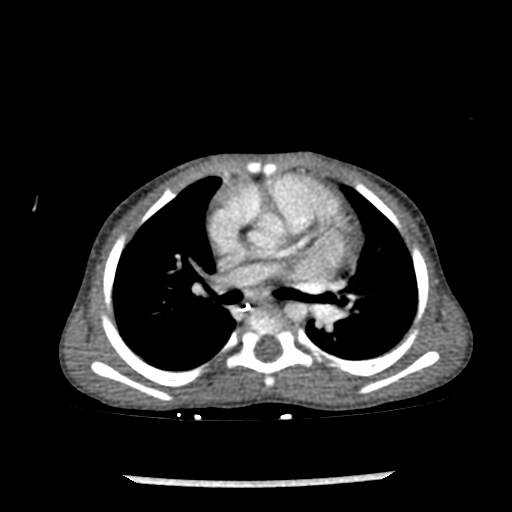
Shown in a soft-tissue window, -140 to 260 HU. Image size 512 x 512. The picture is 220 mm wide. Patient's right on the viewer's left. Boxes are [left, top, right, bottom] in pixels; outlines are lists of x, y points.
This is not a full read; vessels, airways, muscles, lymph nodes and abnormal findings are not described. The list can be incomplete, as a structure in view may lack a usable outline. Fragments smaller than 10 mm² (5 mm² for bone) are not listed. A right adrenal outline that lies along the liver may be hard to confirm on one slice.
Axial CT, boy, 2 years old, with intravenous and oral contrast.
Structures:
Right lung: outline 208,176 215,176 221,181 209,200 204,222 215,268 208,273 188,258 202,279 191,285 191,293 208,298 212,293 221,296 233,290 239,291 241,298 237,302 223,306 235,321 235,326 223,346 203,363 189,369 162,369 136,353 120,334 112,297 116,269 124,249 139,228 186,187
Heart: outline 282,175 312,177 338,190 359,224 362,233 359,250 343,271 321,281 305,285 270,283 254,286 242,283 226,272 212,251 208,233 212,205 219,194 234,185
Esophagus: [235, 301, 256, 315]
Spinal canal: [254, 336, 281, 360]
Left lung: [295, 293, 348, 305]; outline 343,187 361,195 394,226 411,258 417,288 415,313 407,330 392,347 365,359 346,359 329,353 306,333 309,321 318,330 331,333 334,324 351,313 359,297 347,288 358,266 365,233
Bones: outline 94,362 100,362 105,364 122,376 147,388 163,392 170,398 162,399 119,380 100,375 92,369 92,364; outline 104,316 111,323 126,347 145,364 158,370 170,373 191,372 201,366 203,367 202,371 192,380 176,386 164,385 144,376 129,365 112,345 104,329; outline 121,238 123,238 123,243 115,266 113,280 109,291 109,302 107,303 105,300 106,297 104,293 104,272 106,262 115,244; outline 167,190 174,194 173,197 143,220 146,213; [224, 334, 236, 348]; outline 252,317 256,320 266,317 268,321 273,320 271,331 262,333 255,342 252,351 257,360 263,363 271,363 278,359 283,353 283,348 277,334 289,332 293,337 294,347 309,356 311,358 311,363 309,365 295,363 269,373 257,371 240,364 229,366 227,363 228,359 238,355 243,349 243,336 248,332 255,334 258,333 251,323; [248, 161, 275, 174]; [266, 378, 273, 385]; outline 299,330 302,330 309,341 319,350 345,361 365,361 383,357 397,349 414,332 416,333 409,347 393,363 370,375 359,375 343,370 336,365 327,366 320,362 314,352 298,339; outline 359,184 369,190 392,212 398,222 398,226 357,189 356,187; outline 428,352 436,352 438,355 438,358 433,363 422,367 418,370 412,371 376,389 367,392 363,392 361,390 370,384 396,375 409,367; outline 414,250 417,250 423,259 427,271 428,284 425,306 419,317 418,315 420,300 418,281 413,259
Skin surface: outline 230,152 315,152 371,172 405,194 427,223 445,277 469,324 471,351 463,368 444,385 418,397 351,411 320,411 278,403 134,411 106,405 79,391 62,368 60,340 90,251 106,219 121,202 157,176 192,160